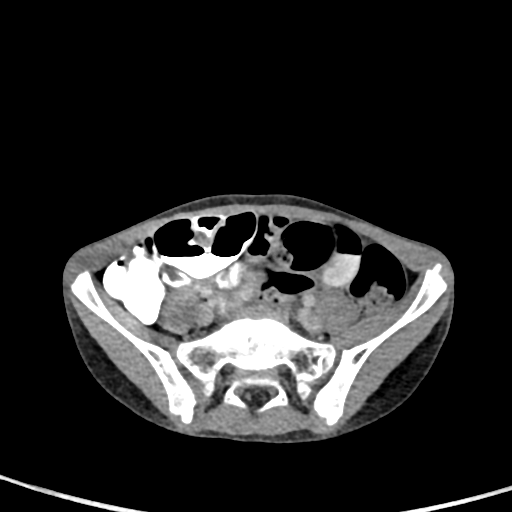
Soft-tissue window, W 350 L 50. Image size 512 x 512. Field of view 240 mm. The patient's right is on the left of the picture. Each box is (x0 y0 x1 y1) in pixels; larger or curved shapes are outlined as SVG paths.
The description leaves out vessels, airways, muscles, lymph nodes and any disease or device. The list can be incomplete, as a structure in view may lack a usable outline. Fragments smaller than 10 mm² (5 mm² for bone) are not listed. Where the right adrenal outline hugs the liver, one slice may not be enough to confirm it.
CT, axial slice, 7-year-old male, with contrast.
On this slice:
Large intestine: outline M144 236L152 237L155 250L161 260L160 268L171 280L182 279L175 270L182 272L190 279L182 286L165 287L159 313L150 323L143 322L133 315L120 299L106 291L103 284L104 272L109 264L117 257L127 254Z; outline M300 219L331 225L335 231V248L327 263L316 273L315 288L287 305H265L256 298V290L260 283V269L270 256L272 239L290 222Z; outline M374 241L386 246L399 259L406 273L407 286L402 298L391 307L371 315H363L356 310L350 301L348 285L358 269L362 250Z
Small intestine: outline M244 209L282 214L290 220L271 238L267 257L258 270L253 296L219 317L216 283L212 280L200 282L163 261L153 233L172 219Z; outline M335 223H340L352 228L360 237L362 243L355 272L347 282L340 287L330 286L324 283L321 279L322 271L329 263L336 250L337 232L334 225Z
Bones: outline M84 272L89 274L103 305L120 325L137 338L161 348L170 355L195 400L192 417L188 423L184 422L179 414L173 413L169 409L168 395L164 385L145 355L122 333L91 310L72 291V284Z; outline M244 318L273 319L307 340L330 345L335 352L331 367L316 379L304 382L309 391L303 396L305 392L298 390V384L303 380L295 378L292 368L286 363L265 369H244L226 362L215 371L212 389L207 394V383L179 360L178 348Z; (225 382 244 407); outline M248 379H267L276 382L285 393L286 403L284 405H275L266 409H262L269 401L278 395L279 389L275 385L270 383H249L246 381Z; outline M437 264L440 265L438 274L446 288L425 311L398 328L370 352L349 387L341 415L334 423L328 424L326 418L314 408V402L318 393L333 376L343 351L379 336L399 320L416 298L426 272Z
Skin surface: outline M268 194L307 198L439 251L453 273L454 299L449 329L435 361L415 391L393 411L356 431L321 441L259 443L201 438L176 433L143 419L105 391L80 356L64 305L63 275L68 261L78 250L96 240L191 202L219 195Z